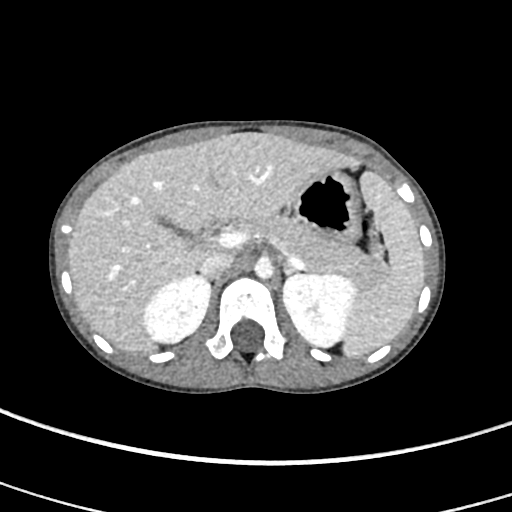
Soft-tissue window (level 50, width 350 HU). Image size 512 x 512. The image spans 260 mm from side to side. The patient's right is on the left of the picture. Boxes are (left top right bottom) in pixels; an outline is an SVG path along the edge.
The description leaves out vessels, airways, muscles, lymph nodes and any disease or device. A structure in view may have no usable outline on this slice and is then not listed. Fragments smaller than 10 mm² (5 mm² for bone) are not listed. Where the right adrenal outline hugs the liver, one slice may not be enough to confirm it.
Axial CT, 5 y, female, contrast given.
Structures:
[{"structure": "vertebral canal", "location": ["outline M242 320H252L256 322L262 329L261 341L258 347L253 351L246 352L237 349L232 340L231 331L233 327Z"]},
{"structure": "liver", "location": ["outline M244 133L279 136L352 156L359 163L314 176L284 201L271 217L230 223L209 233H199L164 213H157L155 220L159 227L170 230L178 238L204 245L207 255L192 273L157 286L148 297L141 324L147 339L157 349L152 353H138L119 348L89 324L76 300L68 246L81 208L110 175L137 156Z"]},
{"structure": "gallbladder", "location": ["(156 214 190 236)"]},
{"structure": "spleen", "location": ["outline M366 171L377 173L389 185L411 217L421 247L424 279L417 302L397 334L377 349L350 358L343 350L350 310L361 294L381 287L391 270L390 252L380 222L363 194L361 177Z"]},
{"structure": "stomach", "location": ["outline M333 171L347 174L357 189L361 225L359 236L354 242L329 238L297 220L278 215L283 205L312 180Z"]},
{"structure": "pancreas", "location": ["outline M272 219L291 220L328 240L355 248L382 264L387 272L385 280L373 289L361 291L356 283L345 275L309 270L277 239L245 233L236 228L240 224Z"]},
{"structure": "duodenum", "location": ["(191 230 220 245)"]},
{"structure": "large bowel", "location": ["(356 217 370 252)"]},
{"structure": "right kidney", "location": ["outline M190 276H201L210 285L208 304L200 324L190 335L177 343L163 344L151 340L144 326V311L152 294L168 283Z"]},
{"structure": "left kidney", "location": ["outline M299 273L340 275L357 287V294L347 311L345 333L329 347H318L308 342L296 329L284 306L282 300L284 283L289 277Z"]},
{"structure": "bone", "location": ["(59 225 71 233)", "(62 272 71 293)", "(94 335 112 352)", "(150 352 173 362)", "outline M240 279L258 282L269 292L277 329L284 339L280 358L268 356L264 347V328L257 321L245 315H242L231 327L229 334L232 348L222 358L214 356L206 344L217 333L219 327L222 294L228 286Z", "(311 349 330 361)", "(368 345 389 362)", "(397 184 413 202)", "(418 287 430 311)", "(420 226 431 246)"]},
{"structure": "body surface (skin)", "location": ["outline M211 120H302L347 128L380 145L418 183L435 212L443 237V290L426 331L395 365L362 383L324 393H285L256 388L178 393L149 387L116 373L92 356L75 338L56 304L49 271L50 231L63 198L87 169L116 148L164 128Z"]}]